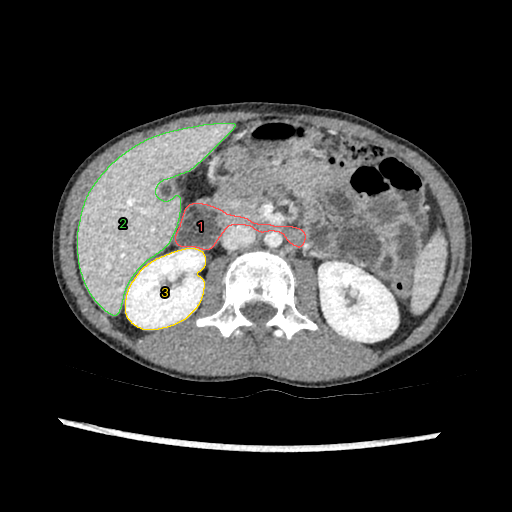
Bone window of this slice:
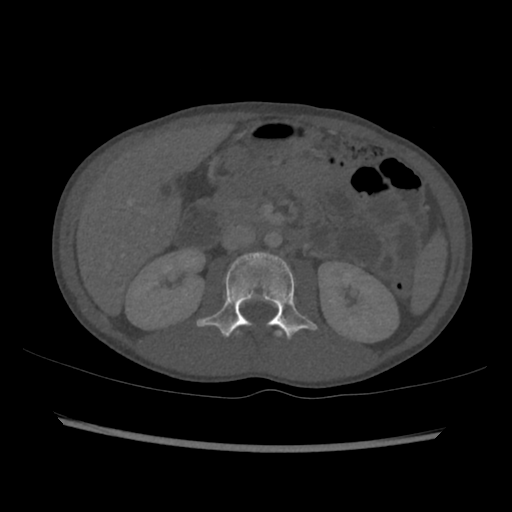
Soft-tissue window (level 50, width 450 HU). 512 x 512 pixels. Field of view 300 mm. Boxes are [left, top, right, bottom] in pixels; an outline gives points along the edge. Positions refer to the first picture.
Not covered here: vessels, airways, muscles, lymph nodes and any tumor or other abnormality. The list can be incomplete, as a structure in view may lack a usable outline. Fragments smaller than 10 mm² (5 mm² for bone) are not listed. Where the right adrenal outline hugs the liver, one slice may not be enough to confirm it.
Axial CT, 10-year-old male, contrast-enhanced.
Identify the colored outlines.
1: duodenum
2: liver
3: right kidney
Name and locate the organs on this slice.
- Liver: outline 213,123 234,123 235,126 193,168 157,185 155,193 160,199 167,201 175,195 180,197 177,226 169,243 133,275 125,289 119,312 116,315 108,313 89,293 78,263 77,231 88,192 112,162 140,142 165,132; area 46.9 cm²
- Gallbladder: [158, 181, 175, 199]
- Spleen: outline 437,229 441,230 445,240 446,253 443,278 437,293 428,306 420,313 414,314 411,308 411,296 415,262 422,249; area 6.7 cm²
- Stomach: outline 275,119 293,120 310,126 319,132 319,137 311,146 299,153 290,155 263,155 256,153 246,142 248,132 262,122; area 7.3 cm²
- Pancreas: outline 210,197 235,198 251,202 260,210 267,220 261,222 254,221 247,216 230,213 217,205 200,200; area 2.8 cm²
- Duodenum: outline 192,203 207,204 227,214 244,217 258,224 296,227 304,232 305,239 303,244 298,247 290,243 278,231 261,232 249,225 232,224 224,230 209,249 180,246 175,241 175,235 185,208; area 9.2 cm²
- Small bowel: outline 232,145 243,146 273,164 309,151 319,154 328,149 342,155 352,165 372,165 388,155 397,157 422,179 425,186 423,207 428,226 421,233 414,264 398,263 390,277 385,279 367,267 341,258 322,256 307,240 302,201 281,185 272,185 245,196 220,195 214,166 219,154; area 54.5 cm²
- Large bowel: [182, 178, 192, 193]; outline 343,138 353,139 358,142 370,142 378,144 386,148 388,151 384,156 371,163 361,161 354,164 340,151 340,142; outline 399,265 404,265 411,269 410,291 406,298 398,296 391,285 392,275 395,268; area 5.5 cm²
- Right kidney: outline 185,248 198,249 205,256 205,265 197,273 204,281 199,304 185,319 173,325 158,329 137,327 125,313 125,299 131,282 151,261; area 17.0 cm²
- Left kidney: outline 329,261 355,266 387,288 398,310 397,325 389,336 375,342 363,342 338,333 328,324 321,308 318,268; area 17.0 cm²
- Bone: outline 256,251 276,255 288,265 294,278 294,306 301,315 317,326 316,329 302,328 289,339 284,332 277,336 274,333 280,328 277,325 266,325 277,313 277,308 259,298 247,300 240,306 240,313 251,325 238,326 237,334 234,330 225,337 214,325 196,324 198,319 213,315 223,306 224,279 230,265 245,253
- Body surface (skin): outline 236,102 299,104 352,114 417,146 448,175 461,195 469,219 469,274 453,315 423,348 371,377 335,387 295,387 259,377 188,381 150,369 119,353 93,334 74,314 56,277 52,239 60,199 77,168 103,144 136,126 197,106